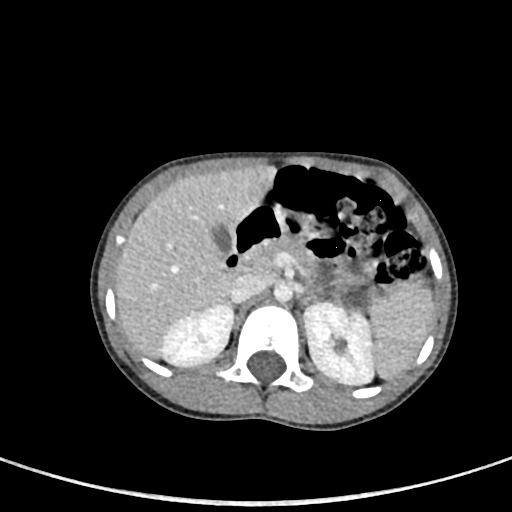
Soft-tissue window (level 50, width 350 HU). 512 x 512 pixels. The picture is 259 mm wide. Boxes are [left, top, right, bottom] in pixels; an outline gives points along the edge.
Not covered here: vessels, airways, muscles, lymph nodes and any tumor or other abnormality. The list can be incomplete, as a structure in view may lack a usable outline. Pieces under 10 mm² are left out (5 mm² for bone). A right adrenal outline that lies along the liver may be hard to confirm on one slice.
CT, axial slice, female aged 5, with contrast.
Structures:
Vertebral canal: outline 263,350 268,350 277,353 283,359 285,366 282,373 275,379 270,381 263,381 259,379 253,374 249,367 251,357 255,353. Liver: outline 265,165 275,166 275,171 263,197 232,225 220,221 213,223 207,231 209,240 221,257 222,269 233,279 227,301 211,302 175,316 161,332 157,346 159,358 142,355 122,330 115,296 117,265 136,219 156,195 176,180. Gallbladder: outline 216,224 227,225 232,233 233,248 229,253 225,255 223,255 218,250 210,235 210,229. Spleen: outline 409,284 423,284 428,287 432,300 431,320 425,338 408,368 398,377 384,380 377,371 374,329 369,312 381,296. The stomach is at outline 279,207 295,214 303,221 305,224 305,228 300,234 289,235 284,232 278,216 277,209. The pancreas is at outline 283,237 289,237 297,240 308,251 315,262 315,265 311,271 307,271 301,267 287,251 281,251 277,253 273,259 274,264 280,269 278,273 262,272 254,268 254,261 262,250 269,243. The duodenum is at outline 262,203 270,204 273,207 282,235 271,239 260,249 247,273 229,273 223,266 223,259 235,248 234,227 250,210. Small bowel at outline 310,224 350,243 372,265 370,282 375,299 366,312 359,307 345,307 331,300 314,300 308,293 305,278 316,268 317,261 300,240 300,236. The large bowel is at outline 284,164 318,166 361,176 383,186 413,228 431,267 431,281 405,283 376,294 372,286 374,265 355,245 265,198 278,168. Right kidney at outline 216,303 229,304 234,313 228,340 221,352 209,361 198,365 177,366 168,363 160,351 160,343 166,327 184,314 197,312. The left kidney is at outline 324,301 346,310 357,308 365,314 373,346 373,378 370,382 358,386 345,385 323,374 313,363 306,340 304,310 310,304. Bone: [106, 292, 114, 315]; [116, 236, 125, 244]; [145, 360, 169, 375]; outline 265,306 275,306 285,310 295,322 299,369 311,380 311,385 302,391 276,383 286,370 286,362 273,349 258,350 247,359 246,366 254,381 234,381 221,375 236,361 240,335 246,320 255,310; [354, 388, 378, 397]; [418, 338, 433, 362]; [430, 252, 441, 276]. Body surface (skin): outline 224,151 329,152 373,158 396,169 426,202 443,231 453,259 457,278 457,311 451,338 440,362 423,384 401,404 370,421 334,430 300,429 257,419 197,419 176,413 149,398 114,363 100,337 90,298 92,263 108,219 125,194 157,167 178,158.